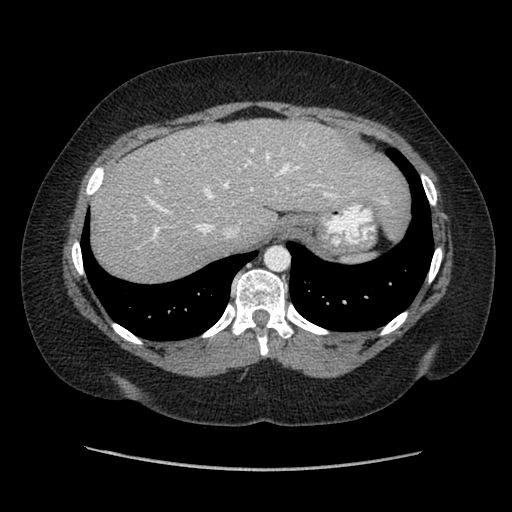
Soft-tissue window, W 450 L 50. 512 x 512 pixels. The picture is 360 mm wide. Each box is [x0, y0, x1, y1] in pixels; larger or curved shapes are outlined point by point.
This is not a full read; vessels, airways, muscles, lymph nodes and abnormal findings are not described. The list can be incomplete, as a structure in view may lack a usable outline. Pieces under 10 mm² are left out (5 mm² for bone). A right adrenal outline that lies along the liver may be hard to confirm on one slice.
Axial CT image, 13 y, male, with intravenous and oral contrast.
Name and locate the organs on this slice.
Spinal canal at outline 256,310 264,310 268,313 269,319 267,323 259,325 253,321 252,316. The right lung is at outline 86,230 89,249 97,265 112,278 141,286 175,282 213,262 239,254 254,255 231,278 227,302 212,325 182,339 149,339 115,321 96,294 82,256 82,237. Left lung: outline 391,148 412,166 427,200 433,242 429,266 409,304 382,325 350,330 323,327 307,319 292,301 292,254 288,244 298,244 320,260 341,266 367,264 395,248 406,236 412,222 412,191 406,176 387,153. Esophagus: outline 286,213 306,213 309,215 309,222 307,225 286,226 281,233 278,233 276,232 277,223 279,219. The liver is at outline 258,118 296,119 322,124 335,130 354,154 375,153 390,161 405,181 409,194 408,216 400,235 390,239 374,206 367,199 354,198 316,211 281,210 269,234 259,242 166,281 125,279 108,271 97,260 90,235 92,202 111,169 121,159 150,142 188,128. Spleen at outline 374,250 378,253 373,259 370,260 348,263 340,261 338,259 340,256 345,254 365,253. Stomach at outline 353,200 366,201 373,208 377,221 377,240 371,248 366,250 329,255 320,248 316,241 315,232 311,226 312,214. Bones at outline 75,243 79,245 81,254 82,273 80,273 77,270 72,259 72,247; outline 97,168 102,169 103,178 99,187 93,193 89,194 86,191 88,182; outline 113,324 117,324 127,330 141,343 135,343 122,337 114,329; outline 252,270 262,270 273,274 283,284 285,312 283,318 291,329 291,334 284,337 275,328 267,327 269,312 263,308 258,308 252,312 252,319 255,324 253,327 247,327 238,334 234,333 233,325 236,320 234,315 224,328 212,336 204,337 203,335 221,318 228,305 235,311 237,310 237,281 241,275; [258, 336, 267, 355]; outline 290,305 304,319 324,329 327,332 324,334 315,334 294,323 287,316 288,308; outline 404,312 407,314 405,319 395,329 388,333 382,334 383,329 393,319; outline 422,175 426,176 431,181 435,189 436,199 434,204 432,204 428,199 422,182; outline 438,248 441,251 441,260 435,275 429,281 429,272 432,259 435,251. Skin surface: outline 268,50 324,54 382,74 415,100 461,157 481,192 495,242 491,304 477,348 456,371 416,383 374,413 324,427 294,428 269,423 233,428 204,427 166,417 131,401 101,399 75,389 50,368 40,353 30,331 22,299 22,241 42,181 90,112 128,80 182,60.